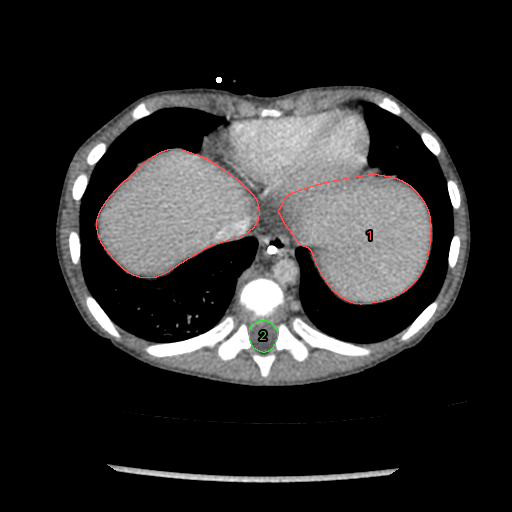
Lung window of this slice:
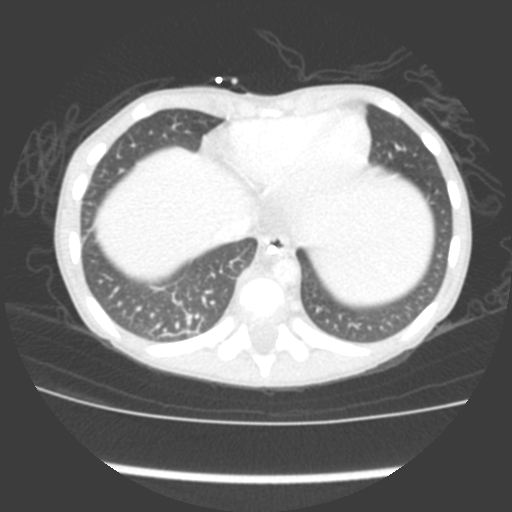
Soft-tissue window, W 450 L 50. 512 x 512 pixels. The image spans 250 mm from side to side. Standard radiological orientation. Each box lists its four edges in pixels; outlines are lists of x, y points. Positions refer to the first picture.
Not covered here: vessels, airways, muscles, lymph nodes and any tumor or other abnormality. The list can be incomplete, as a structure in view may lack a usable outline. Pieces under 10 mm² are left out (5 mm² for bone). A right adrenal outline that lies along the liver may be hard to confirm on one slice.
CT, axial slice, 6-year-old boy, with intravenous and oral contrast.
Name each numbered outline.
1: liver
2: vertebral canal
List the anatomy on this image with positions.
Right lung: outline (166, 108) (199, 110) (223, 121) (202, 137) (196, 151) (176, 145) (155, 151) (138, 161) (108, 192) (97, 209) (92, 226) (102, 251) (130, 278) (151, 283) (166, 278) (185, 263) (222, 244) (254, 238) (257, 247) (251, 262) (235, 279) (233, 294) (225, 310) (211, 327) (201, 332) (196, 328) (184, 329) (184, 339) (155, 341) (120, 326) (90, 291) (82, 268) (80, 210) (96, 165) (114, 141) (135, 122)
Liver: outline (167, 149) (181, 149) (202, 156) (239, 180) (257, 200) (258, 220) (247, 233) (213, 244) (161, 275) (139, 277) (124, 270) (104, 248) (97, 234) (96, 219) (105, 201) (124, 180) (149, 158); outline (368, 174) (397, 178) (418, 193) (430, 216) (430, 244) (421, 273) (406, 290) (389, 299) (360, 304) (342, 298) (331, 289) (311, 251) (295, 239) (278, 209) (292, 192)
Heart: outline (346, 106) (361, 113) (368, 131) (367, 157) (357, 171) (289, 190) (272, 191) (251, 182) (234, 165) (229, 148) (230, 127) (234, 121) (292, 117)
Vertebral canal: left=248, top=320, right=277, bottom=352
Esophagus: left=261, top=236, right=285, bottom=261
Left lung: outline (367, 104) (400, 118) (435, 157) (451, 204) (452, 234) (445, 275) (433, 300) (396, 333) (378, 341) (359, 342) (323, 331) (308, 316) (300, 298) (301, 273) (296, 251) (302, 248) (307, 253) (321, 282) (337, 300) (348, 306) (365, 307) (391, 302) (411, 290) (424, 275) (434, 244) (434, 221) (419, 190) (397, 173) (389, 173) (368, 160) (371, 138) (366, 123)
Bone: left=69, top=232, right=79, bottom=263; left=72, top=175, right=87, bottom=199; left=87, top=144, right=105, bottom=164; outline (88, 298) (93, 299) (106, 315) (118, 334) (116, 336) (103, 328) (93, 316) (87, 306); left=133, top=104, right=148, bottom=118; outline (227, 318) (231, 318) (233, 322) (233, 327) (221, 340) (217, 341) (211, 346) (203, 345) (193, 351) (171, 356) (155, 356) (147, 350) (151, 346) (180, 342) (194, 338) (208, 332) (222, 323); outline (242, 325) (245, 326) (247, 330) (247, 334) (250, 340) (250, 346) (248, 348) (241, 348) (235, 356) (230, 359) (223, 359) (218, 353) (219, 347) (225, 341) (228, 340); left=240, top=278, right=282, bottom=315; left=254, top=355, right=274, bottom=376; left=262, top=110, right=280, bottom=116; outline (281, 326) (286, 327) (288, 331) (306, 348) (307, 355) (302, 360) (297, 360) (294, 357) (292, 350) (290, 348) (277, 348) (276, 340) (279, 333) (279, 328); outline (296, 319) (300, 320) (312, 329) (330, 338) (365, 349) (367, 350) (367, 352) (360, 355) (346, 355) (337, 353) (329, 349) (312, 346) (294, 329) (293, 323); left=380, top=98, right=399, bottom=113; outline (434, 303) (436, 305) (436, 308) (430, 318) (415, 333) (408, 338) (403, 339) (403, 335) (410, 328) (415, 320) (426, 308); left=422, top=133, right=439, bottom=154; left=448, top=181, right=460, bottom=207; left=449, top=236, right=459, bottom=266
Body surface (skin): outline (320, 86) (359, 86) (390, 96) (435, 135) (453, 167) (465, 200) (469, 249) (453, 302) (431, 328) (406, 349) (357, 373) (317, 383) (279, 387) (238, 385) (161, 369) (137, 359) (95, 331) (76, 305) (56, 249) (56, 222) (64, 180) (74, 155) (84, 142) (129, 106) (153, 94) (216, 88) (271, 97)